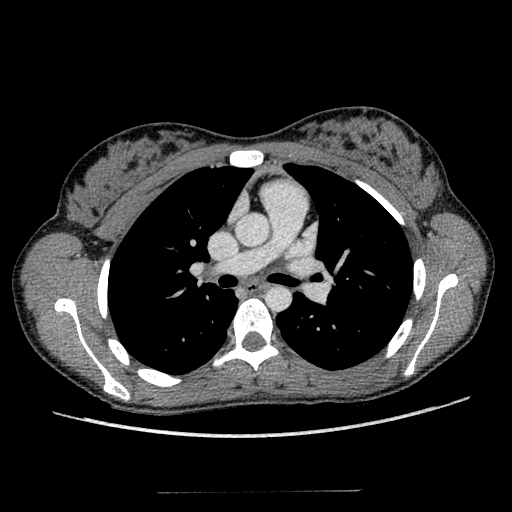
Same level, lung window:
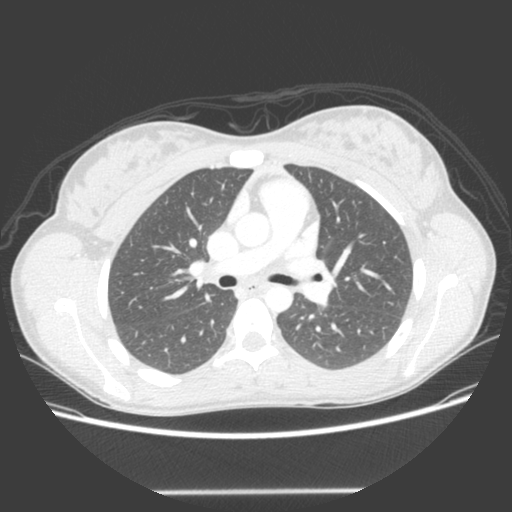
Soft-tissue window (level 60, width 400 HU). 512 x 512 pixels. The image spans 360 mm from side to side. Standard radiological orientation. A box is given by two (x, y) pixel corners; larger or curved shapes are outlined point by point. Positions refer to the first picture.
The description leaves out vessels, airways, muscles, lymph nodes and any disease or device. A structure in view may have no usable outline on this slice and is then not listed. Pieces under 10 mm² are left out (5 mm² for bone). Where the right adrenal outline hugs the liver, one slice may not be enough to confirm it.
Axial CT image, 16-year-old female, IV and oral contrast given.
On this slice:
[{"structure": "spinal canal", "location": ["(243, 332)-(263, 351)"]},
{"structure": "right lung", "location": ["outline (204, 168) (236, 168) (250, 173) (223, 221) (206, 237) (203, 256) (175, 273) (184, 275) (198, 288) (212, 284) (229, 290) (236, 302) (223, 340) (216, 350) (199, 365) (173, 373) (142, 361) (122, 341) (108, 298) (110, 271) (120, 246) (145, 211) (177, 181) with a hole (192, 237) (197, 241) (194, 248) (188, 243) with a hole (183, 286) (186, 290) (182, 295) (175, 299) (167, 297)"]},
{"structure": "left lung", "location": ["outline (290, 164) (320, 168) (355, 185) (396, 222) (407, 244) (411, 289) (399, 323) (378, 350) (350, 365) (331, 368) (306, 358) (287, 342) (277, 322) (278, 316) (291, 306) (296, 295) (324, 308) (351, 250) (346, 247) (330, 269) (317, 256) (320, 214) (308, 189) (287, 170)"]},
{"structure": "heart", "location": ["outline (266, 174) (288, 176) (310, 195) (318, 217) (315, 250) (309, 264) (298, 271) (243, 277) (223, 268) (213, 259) (208, 241) (225, 222) (241, 192)"]},
{"structure": "esophagus", "location": ["(244, 280)-(258, 293)"]},
{"structure": "right breast", "location": ["outline (153, 123) (199, 128) (220, 136) (227, 143) (188, 152) (147, 176) (125, 193) (90, 229) (77, 229) (65, 221) (58, 213) (60, 195) (66, 177) (80, 158) (120, 132)"]},
{"structure": "left breast", "location": ["outline (343, 107) (389, 112) (415, 130) (434, 150) (445, 172) (447, 188) (439, 207) (426, 224) (420, 225) (415, 210) (401, 192) (374, 169) (312, 144) (266, 137) (318, 112)"]},
{"structure": "bones", "location": ["outline (60, 298) (70, 299) (75, 304) (81, 334) (86, 345) (95, 358) (107, 370) (109, 374) (126, 389) (129, 395) (127, 399) (110, 393) (104, 389) (104, 375) (80, 341) (76, 323) (73, 317) (65, 311) (58, 312) (54, 308) (54, 304)", "(97, 261)-(109, 317)", "outline (111, 339) (117, 341) (125, 350) (128, 356) (127, 364) (122, 363) (110, 349) (108, 341)", "(138, 369)-(179, 386)", "outline (252, 298) (259, 300) (265, 306) (269, 314) (272, 326) (270, 339) (269, 341) (266, 341) (257, 331) (249, 331) (241, 341) (241, 346) (245, 350) (251, 352) (269, 345) (275, 348) (277, 353) (274, 356) (270, 356) (263, 360) (258, 365) (257, 369) (254, 369) (253, 366) (245, 360) (238, 358) (224, 360) (220, 364) (215, 365) (214, 362) (216, 360) (221, 359) (236, 347) (233, 326) (234, 319) (239, 307) (245, 301)", "(230, 150)-(262, 166)", "outline (358, 181) (367, 184) (391, 204) (402, 217) (403, 223) (400, 223) (381, 203) (362, 188) (357, 183)", "outline (406, 320) (411, 321) (411, 328) (409, 333) (398, 349) (392, 355) (388, 356) (387, 353) (389, 343) (400, 326)", "outline (452, 273) (455, 274) (458, 279) (458, 282) (454, 286) (449, 287) (442, 294) (440, 299) (439, 310) (437, 313) (438, 316) (434, 328) (415, 358) (413, 372) (407, 375) (405, 371) (413, 359) (418, 346) (428, 332) (434, 318) (433, 317) (435, 315) (438, 293) (437, 289) (439, 283) (447, 275)", "(414, 260)-(426, 298)"]},
{"structure": "skin surface", "location": ["outline (347, 106) (385, 110) (416, 130) (438, 155) (452, 190) (479, 223) (493, 251) (493, 278) (481, 321) (468, 343) (434, 373) (401, 393) (366, 403) (260, 405) (180, 415) (142, 415) (116, 409) (70, 384) (33, 349) (14, 304) (14, 266) (28, 240) (54, 212) (69, 171) (91, 148) (122, 130) (142, 124) (175, 122) (231, 136) (257, 136) (316, 112)"]}]